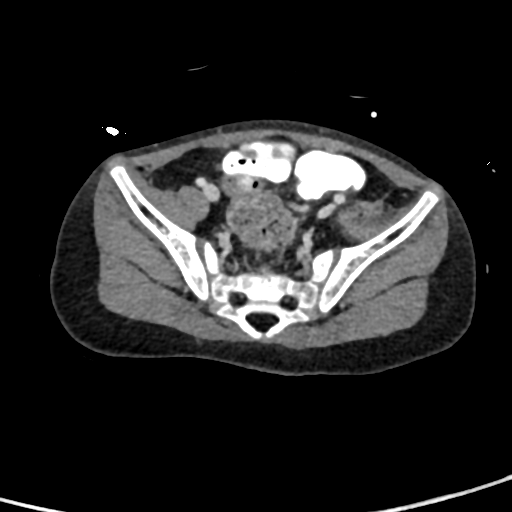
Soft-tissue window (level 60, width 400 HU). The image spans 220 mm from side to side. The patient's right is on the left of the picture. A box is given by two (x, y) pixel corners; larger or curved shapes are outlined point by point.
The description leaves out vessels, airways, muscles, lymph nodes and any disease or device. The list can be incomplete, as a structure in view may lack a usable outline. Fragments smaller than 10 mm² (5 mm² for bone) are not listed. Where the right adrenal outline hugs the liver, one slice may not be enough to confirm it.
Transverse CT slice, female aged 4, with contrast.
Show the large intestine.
Outline (264, 139) (288, 143) (296, 150) (298, 158) (309, 150) (347, 156) (362, 167) (366, 176) (363, 186) (354, 193) (332, 190) (322, 199) (312, 201) (307, 213) (293, 209) (297, 217) (294, 241) (269, 252) (246, 246) (227, 224) (225, 214) (230, 201) (219, 184) (223, 157) (240, 144) with a hole (292, 170) (294, 189) (305, 203) (299, 205) (289, 201) (290, 206) (287, 207) (268, 183) (285, 182); about 18.3 cm² on this slice.
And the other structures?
- Skeleton: outline (116, 166) (123, 167) (138, 191) (162, 215) (195, 238) (195, 250) (206, 274) (208, 295) (205, 299) (200, 298) (192, 290) (165, 245) (134, 213) (110, 173); (204, 243)-(217, 273); outline (220, 274) (222, 277) (218, 282) (223, 286) (231, 283) (230, 278) (235, 280) (239, 276) (257, 276) (268, 280) (270, 276) (275, 276) (286, 281) (307, 281) (317, 292) (317, 297) (311, 307) (299, 308) (307, 316) (306, 320) (293, 321) (270, 336) (266, 335) (267, 332) (280, 321) (280, 318) (271, 311) (252, 310) (248, 312) (244, 319) (261, 334) (256, 338) (244, 331) (235, 321) (217, 312) (227, 303) (218, 301) (212, 294) (212, 282) with a hole (230, 289) (243, 291) (252, 301) (239, 308) (236, 315) (224, 312) (231, 308) (226, 302) (227, 292) with a hole (285, 292) (292, 294) (298, 300) (299, 308) (294, 312) (287, 312) (270, 303) (277, 301); (312, 250)-(332, 281); outline (427, 191) (433, 193) (437, 197) (437, 201) (415, 229) (399, 243) (371, 261) (346, 288) (339, 299) (327, 311) (322, 311) (319, 306) (321, 290) (338, 263) (341, 251) (344, 248) (358, 246) (370, 240) (398, 222)
- Outer skin contour: outline (252, 118) (301, 120) (353, 134) (407, 160) (447, 191) (467, 225) (477, 260) (475, 305) (469, 324) (457, 341) (426, 359) (377, 373) (278, 375) (192, 357) (114, 357) (91, 351) (70, 336) (54, 309) (48, 281) (64, 214) (92, 171) (108, 157) (123, 150)